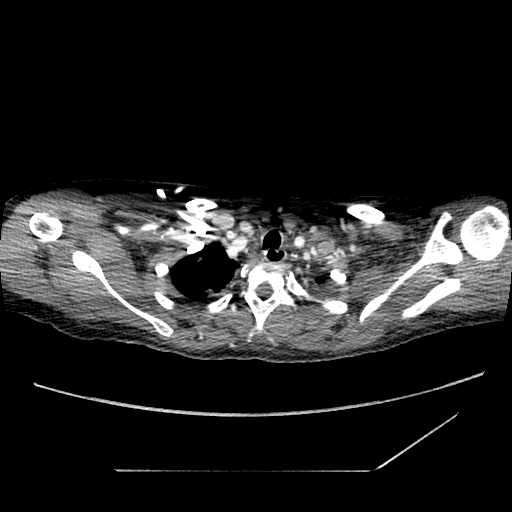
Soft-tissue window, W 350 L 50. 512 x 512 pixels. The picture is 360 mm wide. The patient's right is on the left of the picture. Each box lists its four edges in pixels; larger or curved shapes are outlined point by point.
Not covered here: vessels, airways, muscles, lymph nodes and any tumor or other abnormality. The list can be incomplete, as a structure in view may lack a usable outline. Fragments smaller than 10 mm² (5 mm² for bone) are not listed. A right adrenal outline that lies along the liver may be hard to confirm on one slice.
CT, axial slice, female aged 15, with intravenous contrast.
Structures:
| Label | Position |
|---|---|
| Vertebral canal | left=258, top=284, right=271, bottom=298 |
| Right lung | outline (212, 243) (218, 243) (222, 246) (227, 255) (237, 263) (237, 267) (230, 280) (221, 289) (212, 291) (203, 299) (192, 299) (175, 287) (170, 276) (171, 269) (182, 258) (193, 255) |
| Esophagus | outline (268, 249) (283, 250) (286, 253) (285, 260) (278, 263) (266, 261) (263, 254) |
| Bone | outline (35, 213) (44, 213) (49, 217) (56, 218) (60, 222) (62, 225) (62, 232) (55, 240) (42, 241) (41, 238) (33, 233) (29, 228) (29, 220); outline (76, 251) (83, 252) (93, 258) (98, 263) (106, 281) (122, 299) (141, 312) (157, 318) (167, 324) (172, 330) (171, 333) (169, 335) (164, 335) (157, 331) (156, 328) (149, 321) (132, 311) (110, 293) (98, 277) (91, 272) (78, 269) (74, 265) (72, 257) (74, 252); left=155, top=292, right=172, bottom=308; left=156, top=263, right=168, bottom=276; outline (197, 198) (209, 200) (215, 204) (215, 207) (205, 209) (198, 213) (189, 211) (186, 207) (186, 204) (191, 200); left=187, top=241, right=203, bottom=253; outline (227, 294) (230, 294) (231, 296) (226, 305) (217, 312) (210, 311) (209, 305); left=241, top=265, right=247, bottom=276; outline (259, 265) (261, 265) (262, 269) (267, 273) (277, 272) (281, 275) (283, 279) (283, 289) (292, 300) (292, 304) (278, 304) (266, 316) (261, 329) (256, 327) (256, 318) (243, 293) (248, 291) (249, 273) with a hole (264, 280) (267, 280) (271, 284) (274, 292) (268, 299) (263, 302) (256, 296) (253, 290); outline (290, 272) (293, 274) (295, 280) (307, 294) (307, 297) (301, 294) (298, 295) (288, 289) (288, 280) (286, 277) (290, 274); outline (328, 301) (343, 302) (346, 305) (345, 311) (341, 313) (332, 312) (324, 305); left=330, top=269, right=345, bottom=283; outline (353, 205) (368, 205) (380, 211) (383, 214) (383, 217) (380, 220) (381, 222) (376, 224) (368, 223) (351, 214) (348, 211) (348, 209); outline (445, 213) (448, 214) (450, 218) (441, 228) (441, 234) (446, 240) (454, 243) (458, 247) (462, 255) (461, 260) (457, 263) (437, 261) (423, 265) (393, 289) (387, 295) (387, 297) (361, 321) (360, 316) (364, 308) (373, 299) (388, 291) (401, 276) (421, 259) (436, 225); outline (449, 278) (457, 279) (459, 281) (460, 285) (458, 289) (431, 303) (420, 313) (412, 316) (403, 315) (406, 309) (422, 300) (432, 289); outline (488, 206) (496, 208) (505, 216) (508, 229) (507, 236) (500, 251) (493, 258) (484, 260) (478, 259) (465, 248) (460, 235) (464, 222) (474, 213) |
| Body surface (skin) | outline (102, 178) (176, 182) (222, 190) (306, 196) (495, 194) (502, 199) (510, 215) (510, 296) (502, 315) (495, 321) (427, 335) (383, 351) (312, 363) (196, 359) (134, 343) (73, 337) (16, 313) (5, 303) (0, 274) (1, 217) (8, 202) (25, 190) (54, 182) |